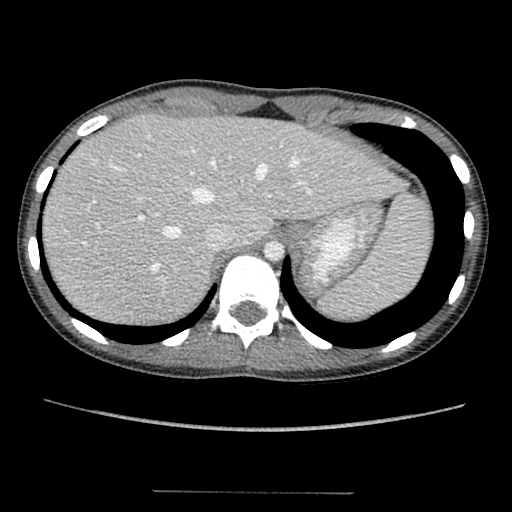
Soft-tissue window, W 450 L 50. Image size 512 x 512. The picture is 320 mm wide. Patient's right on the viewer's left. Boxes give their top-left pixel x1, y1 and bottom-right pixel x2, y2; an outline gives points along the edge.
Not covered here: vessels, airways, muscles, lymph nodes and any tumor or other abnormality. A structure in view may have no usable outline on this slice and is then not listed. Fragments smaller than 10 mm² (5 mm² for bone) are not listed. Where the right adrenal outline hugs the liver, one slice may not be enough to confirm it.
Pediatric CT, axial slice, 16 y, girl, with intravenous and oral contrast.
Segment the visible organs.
Spinal canal: x1=234 y1=301 x2=262 y2=325. Right lung at outline [44, 265, 46, 266, 52, 284, 71, 309, 90, 320, 110, 324, 112, 326, 154, 328, 157, 326, 165, 326, 167, 324, 175, 324, 187, 318, 208, 297, 209, 299, 204, 311, 188, 327, 158, 341, 127, 343, 105, 335, 95, 327, 74, 316, 57, 299, 51, 289, 43, 270]; 7.3 cm². The left lung is at outline [357, 124, 382, 124, 419, 132, 449, 161, 463, 191, 463, 248, 455, 280, 445, 300, 420, 325, 389, 341, 367, 347, 338, 345, 311, 331, 294, 314, 282, 290, 282, 270, 287, 260, 293, 287, 316, 314, 338, 324, 359, 324, 405, 300, 424, 276, 436, 241, 436, 218, 428, 190, 414, 171, 386, 152, 387, 141, 382, 143, 359, 135, 352, 129]; 41.8 cm². Liver: outline [143, 114, 170, 118, 239, 116, 292, 123, 359, 150, 407, 185, 391, 195, 352, 203, 317, 217, 279, 218, 258, 241, 218, 251, 213, 258, 207, 289, 197, 304, 178, 319, 150, 325, 104, 321, 75, 307, 58, 287, 46, 256, 44, 213, 52, 186, 73, 152, 98, 132]; 181.9 cm². Spleen: outline [405, 191, 421, 194, 431, 223, 429, 249, 418, 279, 403, 296, 364, 317, 340, 318, 325, 312, 319, 305, 320, 299, 368, 256, 392, 203]; 28.0 cm². The stomach is at outline [363, 202, 377, 202, 383, 209, 381, 225, 372, 245, 362, 260, 340, 280, 318, 295, 308, 295, 299, 280, 302, 258, 300, 248, 288, 236, 288, 226, 316, 220]; 21.5 cm². Bones: x1=28 y1=237 x2=39 y2=269; outline [49, 166, 53, 168, 51, 176, 43, 191, 39, 192, 36, 189, 37, 179, 40, 174]; outline [72, 319, 78, 320, 94, 329, 107, 342, 101, 343, 83, 334, 72, 323]; outline [99, 115, 105, 116, 107, 118, 103, 125, 88, 134, 78, 135, 77, 131, 83, 123]; x1=163 y1=330 x2=188 y2=346; outline [245, 255, 265, 262, 276, 275, 278, 284, 278, 298, 275, 306, 278, 318, 267, 335, 256, 336, 246, 347, 235, 332, 222, 331, 218, 324, 215, 327, 212, 326, 219, 311, 219, 292, 225, 269, 234, 258] with a hole [246, 299, 259, 303, 268, 313, 252, 326, 242, 325, 228, 313, 232, 304]; outline [284, 306, 287, 306, 292, 316, 303, 327, 319, 338, 328, 342, 331, 346, 326, 349, 313, 346, 301, 334, 295, 322, 292, 319, 282, 315]; outline [411, 332, 415, 333, 415, 336, 408, 344, 388, 352, 382, 351, 392, 341]; x1=402 y1=116 x2=415 y2=127; x1=449 y1=275 x2=464 y2=303; outline [452, 155, 456, 155, 459, 157, 466, 165, 469, 172, 469, 179, 467, 182, 463, 182, 457, 175, 452, 165]; x1=464 y1=211 x2=474 y2=238. Skin surface: outline [187, 78, 258, 88, 331, 88, 378, 96, 419, 110, 459, 143, 471, 160, 483, 189, 489, 223, 487, 248, 481, 277, 469, 305, 437, 344, 420, 357, 398, 367, 339, 382, 301, 384, 251, 377, 177, 381, 113, 367, 80, 351, 54, 329, 32, 300, 18, 260, 20, 206, 34, 165, 56, 137, 91, 108, 148, 84].